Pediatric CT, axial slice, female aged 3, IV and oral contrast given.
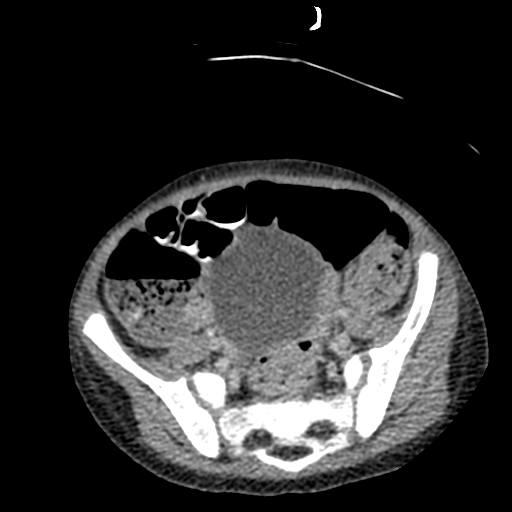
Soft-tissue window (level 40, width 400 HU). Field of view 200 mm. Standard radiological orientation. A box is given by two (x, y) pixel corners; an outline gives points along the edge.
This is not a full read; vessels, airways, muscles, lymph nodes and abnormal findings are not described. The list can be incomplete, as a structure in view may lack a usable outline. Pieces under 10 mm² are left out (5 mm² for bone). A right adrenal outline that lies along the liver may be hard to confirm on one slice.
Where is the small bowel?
Outline (262, 178) (308, 181) (375, 192) (405, 216) (411, 228) (412, 247) (405, 250) (385, 241) (374, 243) (352, 266) (335, 274) (308, 243) (277, 227) (242, 227) (221, 252) (211, 259) (204, 259) (190, 249) (161, 241) (142, 225) (142, 220) (151, 212) (184, 196) (231, 182).
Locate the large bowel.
Outline (133, 227) (160, 244) (191, 253) (201, 266) (207, 323) (185, 341) (160, 346) (138, 343) (126, 333) (110, 308) (102, 284) (104, 269) (117, 242); outline (319, 325) (321, 326) (323, 353) (317, 380) (309, 389) (301, 394) (284, 398) (263, 396) (251, 391) (247, 381) (247, 372) (254, 361) (302, 342); outline (382, 243) (410, 256) (407, 285) (399, 300) (385, 309) (376, 311) (362, 311) (336, 301) (330, 293) (331, 280) (351, 271) (372, 248).
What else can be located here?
Bladder: outline (250, 229) (274, 230) (291, 236) (314, 253) (322, 271) (322, 300) (311, 329) (293, 343) (263, 353) (238, 351) (224, 342) (214, 322) (207, 289) (212, 265) (242, 232)
Bone: outline (92, 314) (100, 314) (104, 318) (122, 351) (143, 370) (168, 382) (177, 381) (181, 377) (185, 379) (187, 389) (196, 403) (207, 411) (214, 423) (218, 447) (215, 456) (207, 456) (200, 452) (153, 389) (110, 357) (83, 331) (85, 323); (193, 372)-(225, 407); outline (347, 396) (350, 396) (352, 407) (352, 421) (346, 438) (348, 445) (322, 455) (297, 471) (287, 471) (261, 459) (254, 460) (254, 455) (243, 453) (233, 456) (228, 451) (231, 446) (219, 425) (225, 412) (242, 410) (259, 402) (274, 404) (295, 401) (308, 404) (312, 400) (331, 402) (343, 400) with a hole (322, 418) (332, 420) (339, 429) (347, 429) (323, 444) (301, 435) (311, 421) with a hole (261, 426) (279, 437) (280, 442) (285, 445) (298, 444) (303, 440) (313, 450) (312, 453) (305, 458) (288, 462) (268, 456) (262, 449) (246, 452) (241, 446) (243, 436) (253, 427); (344, 355)-(362, 390); outline (427, 252) (437, 258) (435, 288) (429, 311) (404, 356) (381, 421) (364, 437) (356, 429) (356, 399) (368, 382) (368, 372) (372, 365) (369, 351) (389, 343) (407, 319) (417, 289) (419, 260) (421, 255)
Body surface (skin): outline (246, 160) (309, 160) (356, 174) (426, 220) (447, 241) (473, 287) (487, 332) (487, 357) (483, 370) (451, 420) (418, 453) (386, 473) (332, 489) (289, 495) (242, 495) (190, 489) (151, 473) (123, 453) (98, 426) (82, 400) (70, 365) (68, 312) (78, 277) (92, 253) (125, 218) (173, 180) (200, 168)